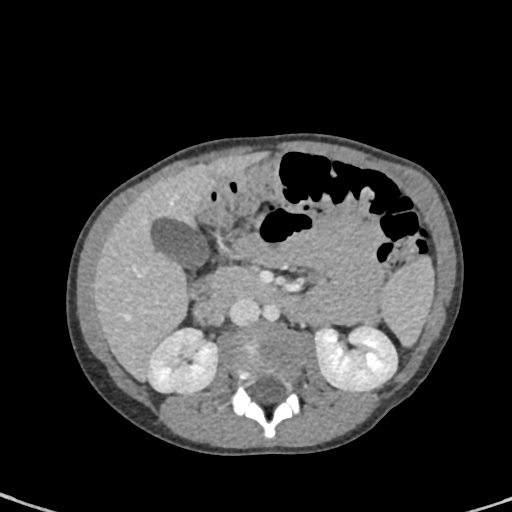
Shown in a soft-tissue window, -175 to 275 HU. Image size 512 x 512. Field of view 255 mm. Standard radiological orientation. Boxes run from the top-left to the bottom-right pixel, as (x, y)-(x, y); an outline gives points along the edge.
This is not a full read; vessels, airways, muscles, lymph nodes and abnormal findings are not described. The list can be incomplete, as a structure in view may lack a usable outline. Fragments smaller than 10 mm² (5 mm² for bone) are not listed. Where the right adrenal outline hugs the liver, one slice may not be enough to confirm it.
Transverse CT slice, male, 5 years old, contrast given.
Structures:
| Organ or tissue | Where |
|---|---|
| Liver | outline (263, 151) (267, 153) (262, 158) (214, 179) (207, 186) (195, 209) (193, 225) (169, 214) (150, 220) (147, 235) (152, 246) (182, 273) (186, 309) (175, 326) (147, 355) (145, 380) (137, 379) (110, 349) (96, 306) (94, 274) (106, 240) (134, 200) (154, 184) (222, 157) |
| Right kidney | outline (184, 328) (198, 330) (205, 339) (215, 344) (217, 349) (215, 377) (209, 384) (193, 393) (179, 394) (175, 391) (163, 393) (156, 389) (149, 380) (150, 356) (167, 336) |
| Gallbladder | (150, 216)-(208, 268) |
| Large intestine | (187, 276)-(212, 301); outline (280, 151) (318, 153) (387, 174) (415, 203) (421, 221) (430, 233) (430, 250) (403, 265) (386, 280) (375, 256) (384, 237) (380, 225) (374, 222) (312, 216) (273, 202) (265, 204) (251, 217) (239, 218) (227, 232) (197, 220) (198, 207) (215, 180) (244, 170) |
| Duodenum | (194, 293)-(239, 325); outline (254, 290) (296, 297) (302, 301) (302, 305) (298, 312) (289, 313) (282, 310) (278, 305) (274, 303) (261, 303) (257, 301) (251, 296) (251, 293) |
| Pancreas | (206, 268)-(260, 298) |
| Small intestine | outline (270, 204) (314, 219) (365, 222) (378, 227) (381, 240) (373, 249) (373, 258) (383, 281) (378, 294) (378, 325) (312, 325) (301, 321) (303, 294) (313, 285) (324, 285) (327, 278) (313, 268) (290, 263) (272, 267) (249, 261) (236, 253) (234, 243) (251, 231) (249, 220) |
| Stomach | (234, 220)-(249, 237) |
| Left kidney | outline (363, 325) (379, 330) (390, 340) (397, 353) (397, 367) (393, 375) (377, 387) (366, 391) (346, 391) (333, 386) (322, 375) (316, 355) (315, 333) (322, 327) (331, 328) (338, 333) (337, 339) (342, 341) (348, 350) (356, 350) (357, 346) (348, 341) (348, 335) |
| Spleen | outline (421, 256) (429, 257) (433, 268) (433, 296) (417, 339) (412, 345) (405, 346) (382, 315) (380, 298) (386, 283) (398, 271) |
| Bones | outline (240, 387) (246, 393) (250, 401) (253, 402) (262, 411) (264, 419) (268, 424) (273, 420) (274, 412) (276, 409) (284, 403) (292, 394) (294, 394) (297, 398) (298, 411) (296, 413) (293, 411) (290, 417) (284, 418) (278, 422) (274, 426) (273, 436) (267, 437) (264, 434) (265, 430) (263, 426) (259, 422) (248, 417) (245, 414) (239, 415) (235, 412) (233, 397) |
| Skin surface | outline (282, 134) (323, 134) (347, 138) (410, 160) (434, 177) (453, 212) (462, 248) (463, 285) (457, 316) (438, 358) (418, 387) (369, 430) (347, 443) (311, 453) (217, 455) (185, 449) (146, 432) (122, 416) (102, 398) (83, 372) (72, 347) (66, 316) (66, 287) (74, 246) (87, 219) (108, 194) (167, 156) (216, 139) |